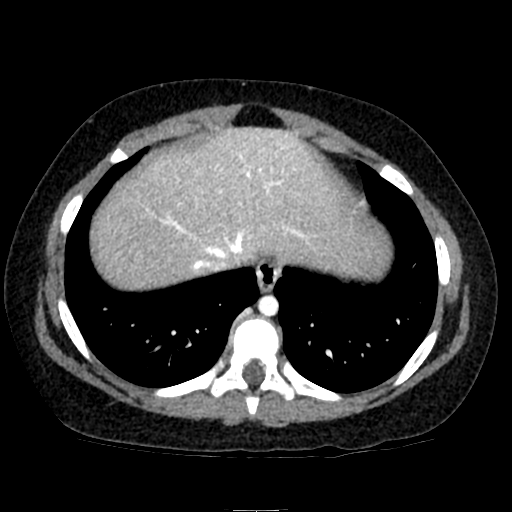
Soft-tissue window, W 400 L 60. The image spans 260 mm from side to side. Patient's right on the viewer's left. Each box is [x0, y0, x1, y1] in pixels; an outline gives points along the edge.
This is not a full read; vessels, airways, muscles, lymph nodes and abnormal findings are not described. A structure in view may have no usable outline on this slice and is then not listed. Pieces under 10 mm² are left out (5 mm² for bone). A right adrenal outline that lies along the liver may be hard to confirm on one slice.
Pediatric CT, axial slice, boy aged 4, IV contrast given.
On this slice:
- Right lung: outline 136,155 140,157 114,180 89,215 85,238 87,255 95,275 103,284 117,294 145,296 248,268 255,275 257,286 257,298 233,318 225,344 213,364 190,379 159,387 129,381 102,362 84,338 66,298 66,242 70,229 84,201 105,174 113,166
- Liver: outline 238,127 282,130 297,137 325,171 343,205 382,235 386,252 379,266 364,275 342,276 263,254 244,266 213,271 154,288 127,289 107,281 92,258 90,230 94,216 111,191 155,156 195,149 225,130
- Spinal canal: [244, 362, 264, 384]
- Esophagus: outline 262,261 267,261 271,263 276,269 275,282 271,290 268,292 264,292 260,289 256,274 256,268 258,264
- Left lung: outline 361,164 402,192 417,209 435,253 437,292 433,316 425,334 392,375 358,391 334,391 305,377 288,358 284,350 284,330 278,316 280,302 274,287 286,269 295,270 312,280 347,288 381,288 390,279 398,259 398,244 390,226 376,212 366,194 359,169 with a hole 327,347 334,354 335,369 323,352
- Bones: outline 60,301 62,301 66,305 83,339 88,357 86,357 78,349 69,336 60,317 60,312 58,308 58,303; outline 78,195 81,196 81,203 69,228 64,232 61,229 61,218 63,212 69,202; [110, 148, 127, 162]; outline 250,319 265,320 275,330 278,339 274,354 277,360 276,370 288,386 293,386 283,372 286,363 306,380 336,394 339,398 323,400 294,390 293,397 287,399 274,389 262,389 260,386 265,379 265,365 257,357 250,358 242,367 241,376 247,385 243,389 227,389 215,396 211,392 214,382 212,380 205,388 178,396 157,395 163,388 181,384 214,368 214,377 221,377 231,366 230,360 234,352 233,336 236,329; [246, 397, 258, 414]; outline 386,165 394,169 404,177 412,189 411,193 407,193 402,190 380,174 383,167; outline 433,332 436,333 435,340 426,357 410,376 401,383 397,384 396,381 408,361 422,342; outline 437,237 443,240 450,259 449,279 445,284 440,281 438,274 438,264 435,247 435,240
- Skin surface: outline 199,78 293,82 369,102 409,125 445,166 474,211 489,244 496,272 497,306 491,340 479,373 462,402 439,425 416,437 363,451 316,449 199,453 88,437 65,424 44,398 20,353 1,299 1,272 22,213 58,152 94,112 112,100 146,86